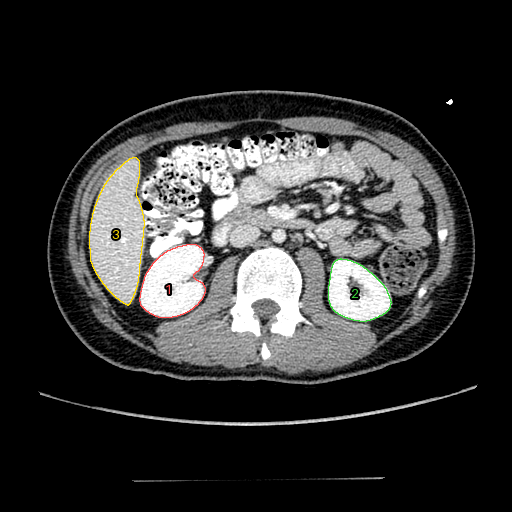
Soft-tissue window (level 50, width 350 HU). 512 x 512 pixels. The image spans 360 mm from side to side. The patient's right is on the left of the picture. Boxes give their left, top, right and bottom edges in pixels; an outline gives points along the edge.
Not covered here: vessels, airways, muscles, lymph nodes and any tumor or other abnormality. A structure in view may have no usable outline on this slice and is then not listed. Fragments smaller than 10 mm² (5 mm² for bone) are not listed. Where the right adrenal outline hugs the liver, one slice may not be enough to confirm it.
Axial CT, 15 y, boy, IV and oral contrast given.
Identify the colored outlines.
1: right kidney
2: left kidney
3: liver
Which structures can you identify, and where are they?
The liver is at outline (132, 157) (139, 160) (136, 195) (144, 227) (138, 282) (127, 305) (116, 298) (96, 274) (90, 261) (89, 231) (94, 206) (104, 184) (117, 168). Large intestine at outline (279, 130) (325, 135) (329, 149) (320, 157) (276, 159) (253, 168) (245, 167) (232, 176) (233, 186) (223, 195) (214, 193) (204, 184) (198, 195) (204, 212) (204, 223) (198, 235) (187, 236) (180, 245) (172, 246) (154, 258) (149, 256) (150, 239) (139, 187) (144, 176) (154, 168) (154, 155) (160, 149) (186, 143) (191, 138) (223, 142); left=378, top=244, right=428, bottom=294. Right kidney: outline (186, 244) (196, 244) (203, 250) (202, 265) (193, 276) (203, 283) (204, 295) (197, 305) (183, 314) (172, 317) (155, 316) (140, 305) (139, 297) (144, 276) (160, 255) (167, 250). The small intestine is at outline (358, 140) (383, 149) (392, 160) (397, 159) (412, 169) (423, 198) (421, 212) (430, 238) (427, 245) (385, 241) (374, 254) (355, 260) (333, 255) (315, 232) (318, 222) (354, 219) (357, 225) (348, 236) (353, 243) (372, 240) (376, 235) (373, 223) (381, 224) (391, 232) (405, 225) (399, 203) (388, 212) (369, 210) (362, 204) (362, 198) (389, 190) (392, 186) (371, 169) (366, 172) (362, 183) (316, 178) (281, 189) (261, 204) (239, 203) (233, 211) (214, 220) (211, 212) (213, 202) (238, 189) (243, 179) (255, 174) (260, 166) (270, 166) (277, 161) (285, 163) (324, 158) (332, 152) (334, 144) (340, 142) (348, 150). The duodenum is at outline (255, 210) (262, 211) (270, 218) (276, 220) (289, 221) (304, 219) (312, 222) (314, 225) (311, 228) (290, 228) (265, 227) (250, 223) (240, 223) (235, 225) (229, 231) (228, 239) (225, 245) (219, 247) (213, 243) (212, 237) (214, 230) (221, 221) (231, 216). Spinal canal: left=251, top=298, right=278, bottom=317. The left kidney is at outline (340, 258) (362, 265) (384, 285) (391, 301) (390, 307) (385, 313) (370, 320) (359, 321) (344, 317) (332, 309) (328, 300) (330, 272) (333, 262). Bones at outline (266, 248) (276, 248) (287, 254) (301, 277) (298, 297) (301, 319) (290, 335) (282, 335) (272, 330) (277, 320) (276, 315) (281, 308) (267, 297) (257, 299) (251, 304) (253, 317) (259, 324) (259, 333) (232, 329) (232, 309) (238, 291) (239, 269) (251, 254); left=262, top=346, right=269, bottom=358; left=439, top=230, right=446, bottom=238. Skin surface: outline (238, 90) (311, 92) (385, 108) (414, 125) (448, 163) (461, 185) (471, 214) (475, 261) (469, 290) (459, 313) (443, 335) (426, 350) (368, 375) (336, 383) (298, 387) (269, 381) (202, 382) (112, 365) (87, 348) (70, 328) (52, 291) (47, 248) (56, 201) (77, 161) (106, 131) (138, 112) (180, 98).